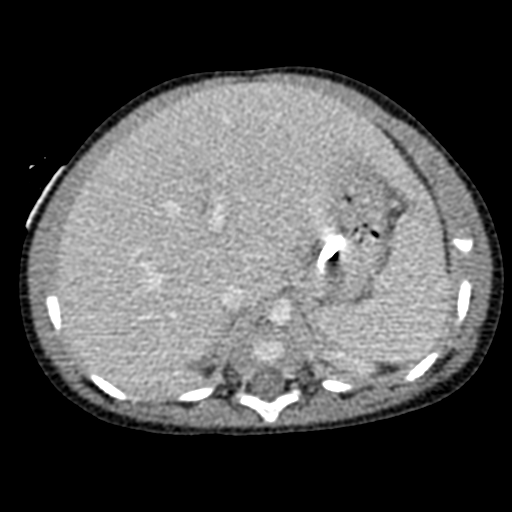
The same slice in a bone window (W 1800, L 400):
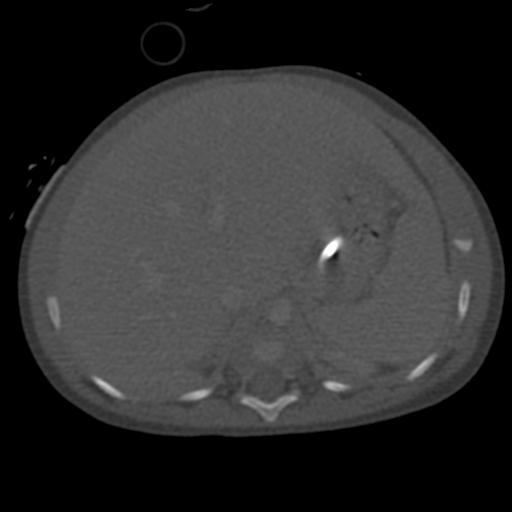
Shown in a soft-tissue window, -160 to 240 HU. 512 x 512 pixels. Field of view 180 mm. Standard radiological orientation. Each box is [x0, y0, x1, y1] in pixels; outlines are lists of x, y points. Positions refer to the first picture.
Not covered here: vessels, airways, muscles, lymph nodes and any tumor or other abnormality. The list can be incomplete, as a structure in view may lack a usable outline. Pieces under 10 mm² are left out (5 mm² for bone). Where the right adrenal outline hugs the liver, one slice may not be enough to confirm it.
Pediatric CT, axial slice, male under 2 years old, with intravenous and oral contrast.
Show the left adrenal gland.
At [310, 325, 320, 342].
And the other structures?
- Spinal canal: [251, 366, 284, 396]
- Liver: outline 246,82 284,83 315,90 366,118 394,147 426,191 440,222 443,244 420,211 379,172 358,157 339,154 325,175 315,237 298,254 289,277 229,313 217,336 196,360 195,368 203,377 201,383 189,391 172,395 147,396 129,392 88,366 68,335 57,283 59,249 68,215 84,184 105,156 153,116 199,92
- Spleen: outline 409,206 421,217 443,256 449,279 447,313 436,338 421,356 403,363 380,361 329,338 314,325 310,313 320,305 356,303 369,296 385,265 394,226
- Stomach: outline 342,156 360,161 381,180 386,194 388,221 382,258 369,283 350,299 331,301 316,293 300,278 297,263 320,235 328,176 333,164
- Right adrenal gland: [201, 336, 222, 367]
- Left kidney: outline 324,348 338,350 365,359 373,363 376,369 371,373 358,373 340,369 329,363 321,356 320,353
- Skeleton: [47, 296, 60, 329]; [91, 374, 125, 399]; [180, 388, 211, 400]; [240, 391, 298, 421]; [323, 380, 350, 391]; [406, 353, 437, 380]; [453, 239, 471, 251]; [457, 280, 470, 319]
- Outer skin contour: outline 279,66 323,68 378,90 414,116 471,179 493,221 503,262 501,312 483,360 462,386 431,405 348,427 261,435 172,435 122,427 95,417 66,398 51,383 26,338 18,284 22,246 34,210 58,171 88,136 112,113 149,88 196,72